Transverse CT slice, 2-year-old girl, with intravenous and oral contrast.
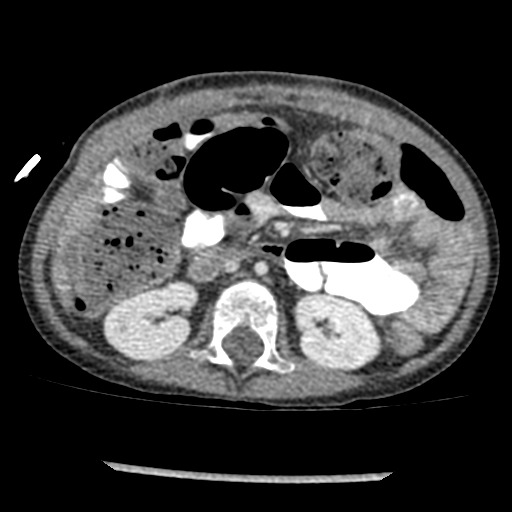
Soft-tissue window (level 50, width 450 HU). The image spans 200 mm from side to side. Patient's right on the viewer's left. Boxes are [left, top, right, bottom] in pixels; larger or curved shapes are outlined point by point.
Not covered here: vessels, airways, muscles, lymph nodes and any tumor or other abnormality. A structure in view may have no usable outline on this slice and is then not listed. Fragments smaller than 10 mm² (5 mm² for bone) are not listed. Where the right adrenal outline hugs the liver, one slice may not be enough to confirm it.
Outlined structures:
The liver is at outline 96,174 100,176 101,195 94,214 83,227 69,237 61,251 61,265 70,290 67,305 63,307 55,295 50,273 54,240 68,207 84,185. Large bowel at outline 172,119 182,124 180,146 187,157 180,175 180,189 186,208 179,223 179,256 175,269 166,279 118,299 98,317 76,315 71,311 73,294 64,263 66,247 93,221 101,206 148,196 145,183 127,166 122,155 136,137; [247, 110, 289, 130]; outline 334,130 370,132 389,141 395,150 397,162 397,190 394,195 376,204 357,206 343,203 329,189 312,169 309,150 317,136; outline 393,319 400,319 408,322 420,332 424,342 422,347 417,352 409,355 396,353 388,348 385,344 387,324. Small bowel: outline 116,154 119,156 120,162 136,181 141,192 135,197 114,202 108,202 104,199 103,195 103,169 107,161; outline 213,111 238,112 249,126 275,128 283,132 290,140 290,157 315,188 327,199 354,209 381,206 399,193 402,187 400,141 411,142 428,153 457,187 474,240 469,280 445,327 428,335 403,315 378,317 351,297 304,289 286,269 288,241 304,237 371,240 377,235 389,235 399,260 422,258 425,250 411,242 409,226 404,222 364,225 276,214 262,227 232,233 192,251 185,249 181,231 190,208 182,179 190,162 190,151 183,135 190,118. Right kidney at outline 171,282 188,284 197,295 188,311 165,311 160,317 161,320 171,315 182,315 189,321 189,332 181,344 171,352 152,359 131,357 114,347 104,330 108,312 124,300. The duodenum is at outline 272,242 284,244 283,256 279,262 255,255 247,255 228,259 222,265 218,273 208,281 196,281 191,279 187,274 186,267 190,260 195,254 205,248 223,243 255,246. Vertebral canal: outline 237,330 249,330 257,334 261,338 263,341 263,350 258,356 245,362 240,362 226,353 224,348 224,340 228,335. Left kidney: outline 307,294 324,294 358,305 369,316 377,331 380,344 377,354 366,364 350,370 325,367 307,359 300,346 295,319 296,304. Bone: outline 245,281 263,286 275,303 274,350 281,358 294,364 294,369 290,373 282,373 256,364 264,352 264,342 248,325 244,327 235,325 221,339 221,347 230,360 228,364 212,361 198,364 189,356 192,350 200,350 212,339 214,314 222,294 231,286. Body surface (skin): outline 228,70 315,74 378,90 428,122 475,173 487,195 497,226 497,283 475,336 438,375 418,387 390,397 321,411 290,411 250,403 156,395 121,387 83,371 55,351 38,332 20,289 20,246 36,203 78,137 99,116 145,90 194,74.